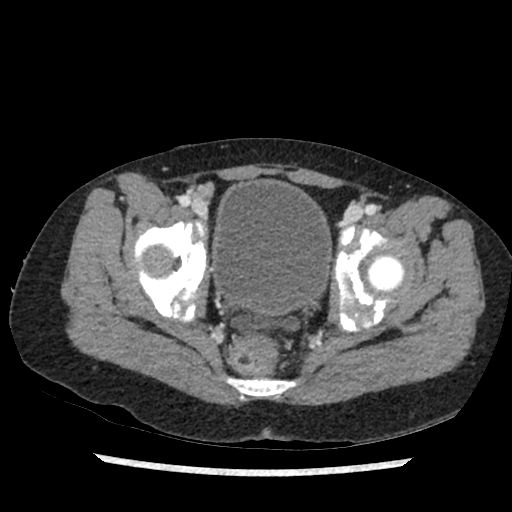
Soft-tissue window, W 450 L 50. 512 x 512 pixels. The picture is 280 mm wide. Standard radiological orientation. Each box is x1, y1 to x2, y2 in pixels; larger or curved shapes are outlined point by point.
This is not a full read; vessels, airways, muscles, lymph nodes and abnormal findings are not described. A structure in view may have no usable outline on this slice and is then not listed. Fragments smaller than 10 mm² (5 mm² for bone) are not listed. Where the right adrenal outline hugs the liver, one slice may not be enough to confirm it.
Transverse CT slice, 9-year-old male, IV contrast given.
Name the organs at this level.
Bladder, rectum, large bowel and head of the left femur.
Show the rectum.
Outline [246, 333, 265, 334, 275, 342, 279, 350, 280, 359, 277, 369, 272, 374, 267, 376, 248, 376, 236, 372, 230, 366, 227, 357, 228, 348, 238, 336].
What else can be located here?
Bladder: outline [256, 179, 279, 180, 306, 193, 322, 211, 330, 235, 329, 270, 323, 291, 315, 300, 278, 315, 255, 312, 230, 302, 218, 291, 213, 275, 213, 240, 222, 198, 233, 185]
Large bowel: outline [239, 312, 250, 312, 275, 318, 288, 315, 296, 316, 301, 319, 301, 326, 297, 330, 284, 335, 273, 335, 257, 331, 239, 331, 229, 323, 231, 317]
Head of the left femur: outline [383, 252, 390, 253, 396, 256, 405, 267, 405, 275, 402, 282, 395, 290, 391, 292, 381, 292, 375, 289, 370, 284, 366, 274, 366, 270, 369, 264, 375, 257]
Remaining bones: outline [179, 222, 185, 225, 191, 224, 192, 243, 202, 243, 205, 250, 205, 268, 191, 297, 183, 299, 184, 290, 182, 289, 172, 299, 171, 306, 175, 303, 179, 305, 178, 316, 174, 317, 165, 316, 157, 310, 140, 282, 140, 272, 143, 271, 151, 278, 166, 278, 178, 270, 182, 264, 181, 258, 178, 255, 175, 256, 161, 243, 149, 245, 137, 257, 135, 245, 139, 237, 150, 228, 166, 228]; x1=183 y1=304 x2=195 y2=320; x1=196 y1=223 x2=203 y2=234; outline [229, 379, 278, 380, 293, 382, 294, 385, 288, 387, 280, 393, 272, 395, 249, 395, 241, 392, 234, 385, 229, 383]; outline [365, 229, 370, 232, 376, 232, 384, 239, 381, 244, 374, 245, 357, 265, 357, 271, 359, 279, 363, 285, 363, 290, 371, 296, 374, 301, 386, 301, 383, 315, 376, 323, 373, 322, 375, 313, 375, 305, 373, 302, 368, 305, 363, 304, 356, 297, 352, 297, 351, 299, 345, 298, 343, 303, 340, 302, 340, 289, 336, 278, 336, 262, 339, 254, 341, 252, 352, 254, 358, 250, 360, 248, 360, 237] with a hole [345, 277, 348, 277, 352, 281, 354, 290, 353, 296, 346, 289, 343, 280]; x1=340 y1=313 x2=356 y2=331; x1=341 y1=227 x2=354 y2=245; x1=364 y1=322 x2=371 y2=326
Body surface (skin): outline [234, 138, 303, 140, 369, 156, 445, 190, 486, 222, 510, 248, 510, 298, 497, 338, 476, 384, 452, 416, 425, 429, 373, 443, 200, 444, 159, 433, 115, 407, 86, 401, 42, 377, 25, 362, 10, 323, 12, 293, 30, 247, 60, 203, 85, 183, 127, 162, 185, 144]